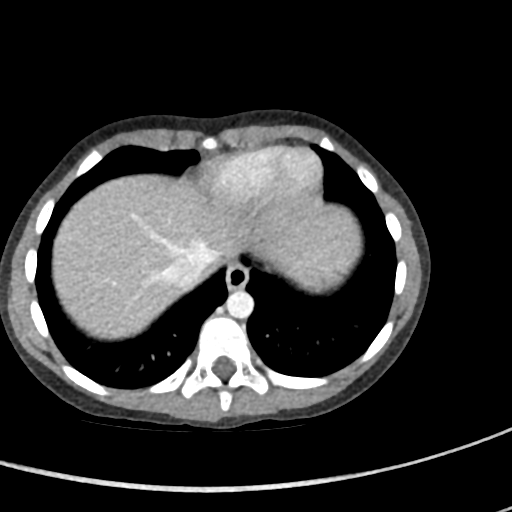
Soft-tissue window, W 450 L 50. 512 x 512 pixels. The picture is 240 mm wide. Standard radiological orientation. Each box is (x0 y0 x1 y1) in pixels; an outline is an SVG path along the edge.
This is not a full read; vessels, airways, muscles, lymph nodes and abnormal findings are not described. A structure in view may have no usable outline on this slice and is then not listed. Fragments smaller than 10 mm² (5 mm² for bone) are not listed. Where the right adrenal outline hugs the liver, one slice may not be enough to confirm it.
Axial CT image, girl, 5 years old, contrast given.
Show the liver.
Outline M134 176L188 178L213 206L237 214L274 210L320 196L324 202L343 205L354 214L363 236L361 256L345 283L324 294L299 288L245 251L234 254L209 273H204L180 256L171 263L170 274L173 284L181 292L150 325L127 339H97L77 326L59 300L53 278L54 246L64 220L82 197L110 181Z; area 65.2 cm².
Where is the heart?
Outline M276 145L304 146L316 154L322 166L318 192L291 203L253 211L227 210L206 197L199 181V169L204 163L218 156Z; area 14.5 cm².
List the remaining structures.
- Vertebral canal: (212 357 234 378)
- Right lung: outline M126 146L156 152L190 150L196 153L197 159L179 171H134L108 177L83 192L67 208L51 237L47 269L51 295L64 324L85 345L84 351H119L149 338L177 306L220 273L226 291L222 302L199 325L195 344L183 360L160 379L137 387L107 385L75 367L50 331L36 286L38 251L56 205L81 176L111 152Z; area 23.9 cm²
- Left lung: outline M317 147L337 156L373 195L393 241V294L383 324L354 359L323 375H290L266 363L248 335V321L256 307V300L247 289L251 275L265 276L285 290L295 302L320 311L323 304L341 299L357 283L372 256L360 215L352 205L327 196L324 184L326 169Z; area 29.4 cm²
- Esophagus: (226 263 247 290); area 1.1 cm²
- Bone: (25 249 36 282); (30 301 47 336); (35 200 53 233); outline M64 366H68L90 379L102 387L106 393L103 395L95 393L77 384L66 375L63 369Z; (77 151 101 175); outline M187 360L190 361L189 367L181 383L174 390L160 393L150 391V389L153 386L173 374Z; outline M219 317L235 322L243 330L250 363L267 383L264 393L260 394L248 385L240 384L235 387L229 385L237 367L227 355H219L212 362L211 371L219 379L221 383L219 386L207 385L188 398L182 393L186 380L197 366L200 337L204 325L209 320Z; (203 138 215 148); (220 391 231 410); outline M268 370L285 376L300 378H318L324 379L326 381L321 385L311 388H289L275 384L269 377Z; (320 138 333 149); (358 167 377 191); outline M390 322L392 328L389 337L385 343L370 358L363 361L362 359L364 355L375 338L384 326Z; (386 213 401 240); (395 261 406 293)
- Body surface (skin): outline M263 109L306 112L338 126L389 172L411 202L427 241L429 282L418 321L400 354L371 386L335 409L312 417L266 421L225 431L99 417L61 399L29 370L1 331V244L30 197L78 142L113 122L156 114L210 117Z